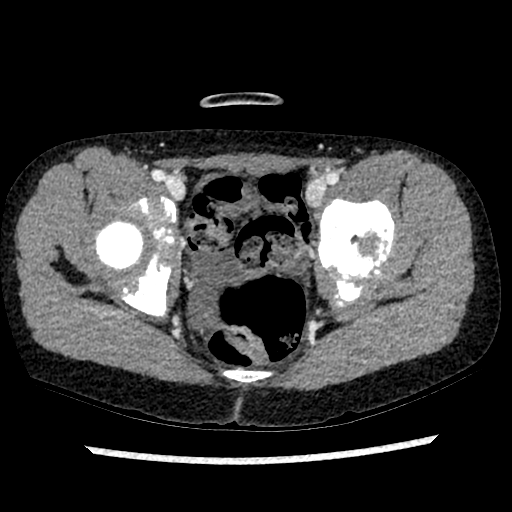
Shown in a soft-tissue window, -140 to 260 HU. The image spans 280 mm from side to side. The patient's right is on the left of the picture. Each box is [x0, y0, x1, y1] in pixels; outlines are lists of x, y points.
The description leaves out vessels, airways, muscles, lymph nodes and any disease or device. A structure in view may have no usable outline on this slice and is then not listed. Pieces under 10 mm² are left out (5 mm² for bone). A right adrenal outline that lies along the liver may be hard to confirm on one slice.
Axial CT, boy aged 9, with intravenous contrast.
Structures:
| Label | Position |
|---|---|
| Small intestine | [194, 171, 255, 212] |
| Large intestine | outline 292,170 301,176 303,200 314,223 311,243 295,270 270,269 253,273 219,252 207,251 194,257 187,254 184,214 192,194 204,194 225,210 240,214 254,205 256,182 262,173 |
| Rectum | outline 270,271 298,279 309,296 309,313 300,350 288,362 265,369 240,369 211,360 204,352 203,339 217,317 219,291 229,283 |
| Right femoral head | [96, 222, 142, 267] |
| Other bones | outline 154,256 157,258 157,263 159,265 166,266 170,270 165,292 165,310 161,315 146,313 133,307 124,300 125,291 132,294 138,289 138,280 146,272 148,265; [138, 198, 147, 212]; [154, 228, 173, 243]; [162, 198, 175, 219]; [225, 370, 268, 381]; outline 336,199 355,203 376,200 387,208 393,221 393,238 385,259 365,277 352,276 349,279 360,289 358,296 350,301 337,294 337,282 341,274 333,266 325,267 318,254 322,214 with a hole 367,232 373,232 380,238 378,257 375,260 361,255 357,245 350,239 353,235 362,236 |
| Skin surface | outline 197,128 375,136 414,144 450,161 468,178 481,199 497,259 500,314 494,337 485,353 465,371 395,403 298,427 193,425 165,421 112,407 37,379 22,358 1,299 1,213 15,180 36,157 65,142 104,134 |